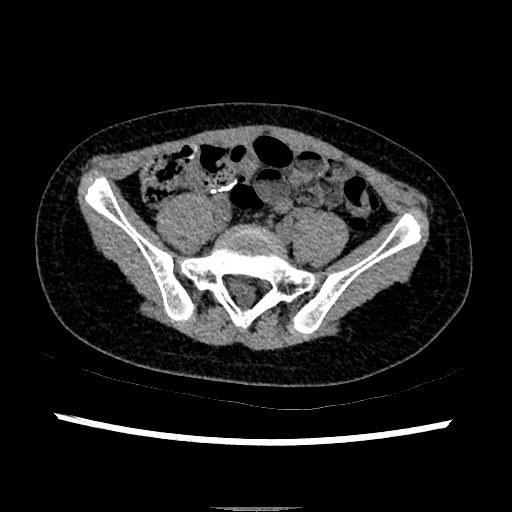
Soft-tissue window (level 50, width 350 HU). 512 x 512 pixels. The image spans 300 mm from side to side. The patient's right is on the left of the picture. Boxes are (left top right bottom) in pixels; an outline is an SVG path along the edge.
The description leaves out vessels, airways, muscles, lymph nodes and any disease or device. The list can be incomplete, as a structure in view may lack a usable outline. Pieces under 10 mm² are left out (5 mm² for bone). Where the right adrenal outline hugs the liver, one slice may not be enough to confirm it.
Axial CT, female, 9 years old.
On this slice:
| Label | Position |
|---|---|
| Small intestine | outline M262 134L275 136L295 150L310 149L348 162L355 172L340 185L341 201L333 206H314L294 201L287 212L280 213L263 198L252 182L240 181L229 159V152L232 147L248 143Z |
| Large intestine | outline M187 142H212L223 146L227 151V160L235 171V183L254 186L264 203L263 207L255 211H240L229 202L228 190L205 193L185 188L179 189L158 208L147 206L142 199L140 187L143 165L152 157Z; outline M356 174L361 175L366 180L367 192L369 194L374 193L379 200L378 208L367 216V224L361 231H355L348 226L349 215L345 207V200L342 193L343 183L346 179Z |
| Skeleton | outline M99 178L106 180L128 223L145 240L171 257L173 262L172 273L193 305L192 312L186 319L176 320L169 316L150 264L132 237L122 227L87 202L85 197L88 189Z; outline M217 250L250 257L276 256L292 268L311 274L314 282L309 289L291 300H280L265 309L243 327L233 321L212 290L200 289L182 271V263L185 260L204 258Z with a hole M224 273L257 276L267 279L273 287L251 310L242 315L222 283L221 276Z; outline M405 214L412 216L419 226L420 238L361 271L337 297L314 330L304 333L296 329L294 317L318 294L327 278L333 273L354 266L371 255L386 240Z |
| Outer skin contour | outline M223 102L291 104L334 114L403 146L443 178L467 224L472 272L460 309L422 350L384 371L339 385H241L170 375L125 363L89 346L60 322L40 283L34 242L40 201L57 167L78 144L114 124L163 110Z |